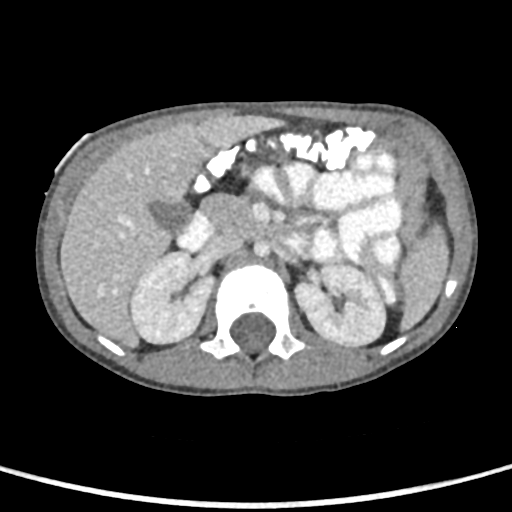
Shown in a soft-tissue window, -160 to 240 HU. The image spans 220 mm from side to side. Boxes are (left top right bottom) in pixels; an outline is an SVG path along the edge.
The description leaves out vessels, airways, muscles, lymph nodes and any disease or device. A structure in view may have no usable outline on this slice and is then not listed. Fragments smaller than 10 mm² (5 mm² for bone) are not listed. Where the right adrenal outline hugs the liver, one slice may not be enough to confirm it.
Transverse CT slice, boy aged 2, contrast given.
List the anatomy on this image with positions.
[{"structure": "spinal canal", "location": ["(233 313 272 352)"]},
{"structure": "liver", "location": ["outline M236 115L266 116L285 124L253 133L204 160L181 201L151 199L147 202L149 219L169 235L170 241L164 252L145 268L131 290L129 318L139 344L131 347L102 333L75 307L60 263L62 242L78 192L108 156L136 138L201 120Z"]},
{"structure": "gallbladder", "location": ["(148 201 192 235)"]},
{"structure": "spleen", "location": ["outline M436 219L443 222L448 241V258L443 280L426 312L410 327L400 331L399 327L406 306V295L400 281V268L409 251Z"]},
{"structure": "pancreas", "location": ["(200 194 273 240)"]},
{"structure": "duodenum", "location": ["outline M196 210L202 212L208 218L213 226V232L200 249L193 253L188 249L178 247L176 243V238L188 228Z", "(280 231 309 255)"]},
{"structure": "small intestine", "location": ["outline M377 140L397 157L394 193L401 208L398 240L403 256L393 284L395 307L386 304L373 280L362 269L345 262L321 264L302 259L309 251L310 237L301 230H281L283 224L304 223L335 228L339 222L336 213L292 210L247 186L267 164L280 166L292 159L310 164L321 174L345 170L355 149L366 152Z"]},
{"structure": "large intestine", "location": ["outline M344 126L370 128L376 132V137L366 150L355 147L343 169L327 170L318 163L293 157L282 163L269 161L246 177L228 173L204 193L189 192L205 162L215 158L220 151L226 152L248 138L258 134L301 130H320L330 134Z", "outline M384 134L413 147L425 161L429 173L425 226L419 238L407 250L400 239L403 209L396 191L400 159L380 141V137Z", "(396 282 404 310)"]},
{"structure": "right kidney", "location": ["outline M176 251L189 254L191 270L187 279L170 296L167 304L169 306L178 302L200 279L212 276L214 282L194 330L176 341L153 343L145 339L134 324L131 314L132 294L143 274L158 258Z"]},
{"structure": "left kidney", "location": ["outline M336 264L354 267L363 273L381 299L385 311L383 329L368 343L350 346L325 338L315 329L298 303L295 288L300 283L313 284L325 294L329 292L321 270L325 266Z"]},
{"structure": "bones", "location": ["(98 336 123 355)", "outline M246 266H260L269 270L283 284L287 295L289 332L304 345L286 359L269 350L276 334V326L260 311L244 312L231 323L229 335L239 348L238 351L218 358L201 347V344L212 341L218 331L216 303L223 279L230 272Z", "(381 338 405 354)", "(446 280 456 295)"]},
{"structure": "skin surface", "location": ["outline M266 100L390 104L419 114L443 134L465 173L477 224L475 270L459 314L434 344L395 369L358 385L306 395L196 396L171 393L135 383L93 361L56 327L44 305L38 284L36 231L42 204L58 164L84 136L130 116L190 103Z"]}]